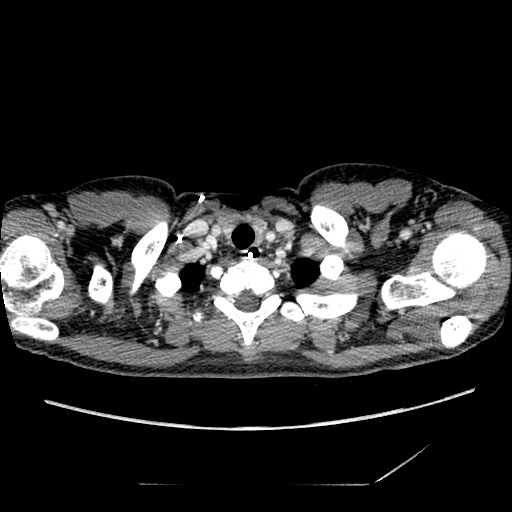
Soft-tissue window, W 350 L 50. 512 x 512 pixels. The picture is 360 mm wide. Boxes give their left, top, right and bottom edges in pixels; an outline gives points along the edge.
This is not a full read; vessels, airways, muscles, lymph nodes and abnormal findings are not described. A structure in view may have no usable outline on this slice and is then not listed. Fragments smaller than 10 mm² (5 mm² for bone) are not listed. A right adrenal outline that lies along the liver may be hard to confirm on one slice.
Transverse CT slice, 14-year-old male, IV and oral contrast given.
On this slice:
The spinal canal is at left=236, top=290, right=258, bottom=309. Right lung: left=181, top=266, right=203, bottom=290; about 2.1 cm² on this slice. Left lung at left=292, top=260, right=317, bottom=285; about 2.5 cm² on this slice. Esophagus: left=236, top=245, right=262, bottom=259; about 1.5 cm² on this slice. Skeleton at outline (22, 236) (31, 236) (43, 242) (63, 276) (63, 287) (57, 297) (44, 300) (39, 307) (36, 304) (23, 314) (24, 317) (44, 319) (53, 324) (57, 328) (57, 335) (53, 339) (35, 337) (16, 329) (12, 322) (18, 316) (10, 313) (5, 303) (1, 271) (1, 264) (4, 262) (1, 258) (6, 249); left=89, top=266, right=112, bottom=302; outline (161, 222) (164, 222) (167, 227) (167, 235) (163, 247) (150, 270) (137, 288) (133, 291) (132, 290) (136, 269) (132, 262) (132, 252) (139, 241) (150, 230); left=155, top=272, right=180, bottom=296; left=194, top=313, right=202, bottom=320; left=211, top=267, right=222, bottom=277; outline (271, 295) (277, 295) (280, 302) (277, 307) (258, 325) (256, 332) (249, 344) (246, 344) (244, 342) (244, 338) (242, 336) (239, 326) (214, 304) (214, 300) (217, 297) (222, 297) (226, 299) (231, 298) (233, 300) (231, 303) (236, 309) (244, 313) (252, 313) (257, 311) (260, 308) (262, 302); left=220, top=258, right=274, bottom=294; left=281, top=294, right=356, bottom=321; left=311, top=206, right=347, bottom=247; left=320, top=255, right=343, bottom=279; left=382, top=272, right=454, bottom=308; left=433, top=233, right=487, bottom=287; left=440, top=316, right=471, bottom=346. The outer skin contour is at outline (350, 162) (391, 166) (426, 176) (476, 196) (507, 216) (511, 240) (510, 294) (499, 327) (480, 345) (446, 361) (402, 371) (352, 377) (216, 379) (128, 377) (102, 373) (34, 355) (17, 344) (1, 297) (0, 280) (1, 216) (14, 198) (62, 192) (91, 180) (123, 175) (158, 178) (186, 192) (257, 194) (296, 184) (320, 168).